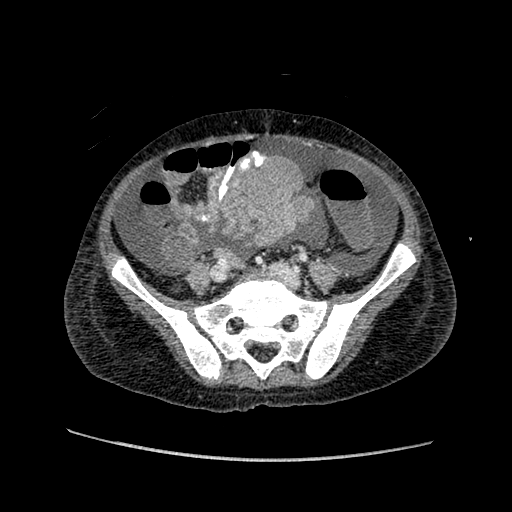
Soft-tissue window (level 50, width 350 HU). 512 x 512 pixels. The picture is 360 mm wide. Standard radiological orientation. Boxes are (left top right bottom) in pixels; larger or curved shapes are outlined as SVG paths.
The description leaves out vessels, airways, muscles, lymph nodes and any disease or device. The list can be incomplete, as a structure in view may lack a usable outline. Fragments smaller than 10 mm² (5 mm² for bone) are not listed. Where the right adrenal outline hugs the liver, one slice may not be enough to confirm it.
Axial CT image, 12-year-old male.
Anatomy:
- Small intestine: outline M237 139L256 141L263 152L283 156L296 163L303 175L302 190L316 199L312 212L294 233L259 251L202 232L203 239L193 261L183 268L172 267L160 248L161 233L169 222L155 224L147 219L138 202L139 188L157 176L161 160L169 153L190 146Z
- Large intestine: outline M327 168L349 169L356 173L365 185L369 199L373 239L362 250H356L350 245L330 214L318 187L317 176Z
- Skeleton: outline M121 259L127 262L139 282L152 297L165 306L184 311L187 314V320L211 344L217 353L220 361L217 378L213 376L209 378L200 374L190 361L183 344L169 322L155 308L112 275L115 264Z; outline M254 280H275L303 300L326 303L325 314L312 331L314 334L301 357L297 361L282 360L265 378L260 377L242 357H226L213 336L198 323L194 312L196 308L223 298L237 285Z with a hole M289 313L298 317L299 326L295 331L285 332L271 327Z with a hole M233 316H240L252 327L237 335L228 334L225 323Z with a hole M247 339L275 340L282 347L270 362L261 364L246 352L243 344Z; outline M399 244H403L410 250L415 261L360 308L345 333L335 361L320 377H311L306 372L310 349L318 334L327 325L328 317L334 305L355 301L366 293L381 277Z
- Outer skin contour: outline M253 108L309 114L335 121L368 140L405 173L425 205L453 280L455 318L445 344L429 362L394 383L349 399L320 405L205 411L167 403L97 377L82 363L68 337L64 294L86 224L101 193L132 156L166 131L200 116Z